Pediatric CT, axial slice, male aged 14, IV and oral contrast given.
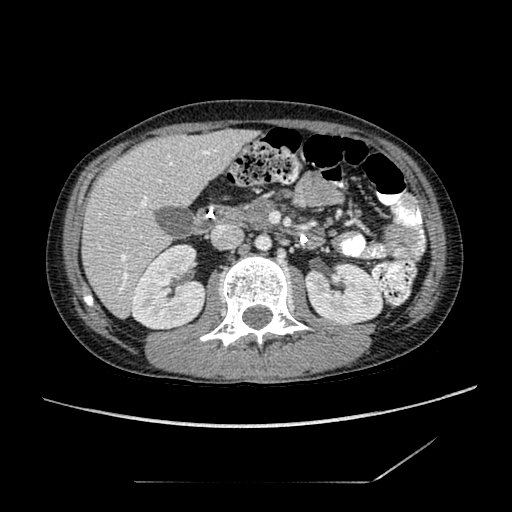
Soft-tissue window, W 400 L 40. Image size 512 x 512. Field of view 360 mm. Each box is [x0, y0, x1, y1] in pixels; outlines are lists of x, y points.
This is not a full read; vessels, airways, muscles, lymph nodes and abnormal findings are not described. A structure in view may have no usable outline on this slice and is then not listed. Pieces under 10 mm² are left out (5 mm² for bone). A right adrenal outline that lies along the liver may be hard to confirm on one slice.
On this slice:
The spinal canal is at [243, 307, 271, 327]. The liver is at outline 226,129 261,132 240,147 231,163 203,188 188,207 166,203 154,209 156,224 172,241 144,266 133,288 129,314 122,319 118,317 96,294 82,258 84,217 97,182 118,160 146,142 177,134 204,135; 72.1 cm². Gallbladder: [155, 206, 192, 238]; 4.9 cm². The pancreas is at [240, 197, 274, 221]; 2.6 cm². The duodenum is at outline 208,204 222,204 237,208 263,224 278,225 294,230 321,234 325,236 325,241 318,249 309,250 273,234 246,229 228,222 219,222 209,231 197,234 193,231 195,214 200,208; 10.8 cm². Small intestine at outline 312,134 361,139 373,152 383,153 400,168 407,181 408,192 417,199 425,231 426,246 416,262 393,257 350,259 333,248 332,238 345,230 357,230 366,244 375,244 391,219 390,207 378,199 359,167 341,163 345,200 339,205 297,208 282,195 297,182 307,167 301,150; 44.8 cm². Large intestine: outline 275,126 292,128 302,135 298,154 302,169 296,179 288,185 275,183 232,187 227,184 222,178 224,173 244,147; [371, 260, 416, 305]; 25.0 cm². Right kidney: outline 180,244 192,246 195,249 195,258 191,267 172,283 178,286 189,281 199,282 205,293 204,302 191,321 171,329 150,329 137,322 131,315 136,286 155,258; 21.8 cm². Left kidney: outline 339,263 361,269 375,284 381,296 382,307 374,317 356,323 333,323 324,319 315,310 307,291 307,274 310,271 318,271 323,274 327,282 330,282 333,267; 17.2 cm². The bones are at [84, 296, 92, 304]; outline 249,256 260,256 278,265 286,275 285,280 289,282 286,307 290,315 307,328 282,335 266,332 262,335 261,343 251,332 227,345 220,338 200,339 224,320 227,302 221,289 223,281 233,266 with a hole 257,303 266,305 273,314 271,321 259,330 250,328 242,321 243,311. Skin surface: outline 210,100 283,100 332,108 386,130 427,161 443,184 455,211 461,233 463,266 459,288 449,312 424,343 397,359 361,371 300,383 242,384 193,383 129,373 102,361 79,342 54,304 46,275 48,231 68,176 93,149 128,128 166,110.